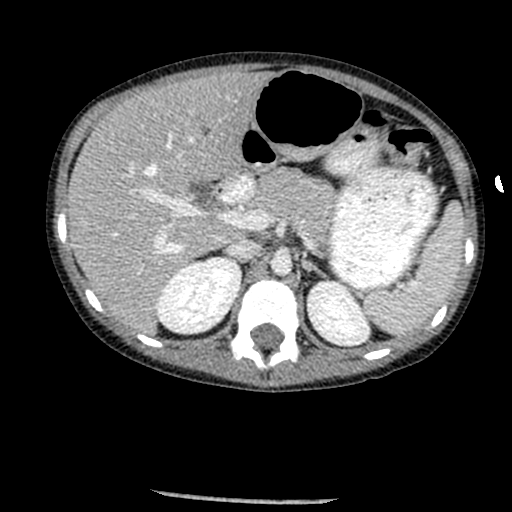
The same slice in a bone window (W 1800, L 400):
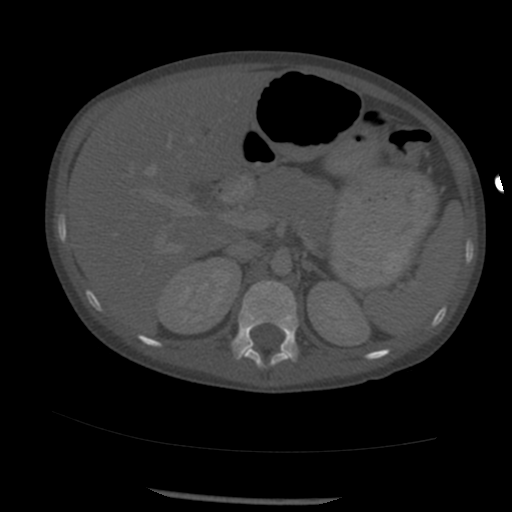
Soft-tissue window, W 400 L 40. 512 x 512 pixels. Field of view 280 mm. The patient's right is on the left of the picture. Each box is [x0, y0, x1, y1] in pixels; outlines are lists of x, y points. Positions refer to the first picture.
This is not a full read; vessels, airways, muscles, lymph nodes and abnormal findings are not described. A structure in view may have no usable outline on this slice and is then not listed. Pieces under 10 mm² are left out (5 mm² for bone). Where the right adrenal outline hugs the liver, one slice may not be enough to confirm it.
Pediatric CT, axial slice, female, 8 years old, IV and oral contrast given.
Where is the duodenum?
Outline 248,130 255,130 265,139 274,155 274,162 270,167 256,175 248,205 240,210 229,210 221,203 220,187 222,181 244,162 243,136; about 6.8 cm² on this slice.
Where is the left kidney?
Outline 322,281 335,281 341,284 357,301 369,323 369,334 366,339 351,346 339,345 328,341 316,330 308,316 306,305 310,291; about 9.0 cm² on this slice.
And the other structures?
- Liver: outline 250,72 273,72 273,75 255,98 241,135 242,164 224,175 191,175 186,180 190,196 200,206 219,214 226,221 232,238 224,245 199,253 168,276 155,302 155,334 142,333 111,313 74,253 67,204 70,178 76,162 95,125 117,105 179,82; about 91.2 cm² on this slice
- Right kidney: outline 213,257 231,258 240,268 239,286 229,309 217,324 204,331 180,333 170,329 157,313 158,299 164,285 175,272 187,264; about 14.4 cm² on this slice
- Gallbladder: outline 191,178 204,178 209,180 216,186 220,196 219,205 216,208 203,205 193,196 189,187; about 2.1 cm² on this slice
- Spinal canal: outline 265,324 270,324 274,326 282,333 280,341 273,347 268,349 259,347 255,343 251,335 253,329
- Stomach: outline 287,69 323,74 356,89 362,96 362,120 378,128 395,156 433,181 438,200 435,222 414,262 398,281 356,293 331,273 328,252 341,189 339,180 317,161 295,159 281,153 252,121 254,106 264,87; about 62.3 cm² on this slice
- Pancreas: outline 275,170 288,170 313,178 329,185 334,190 335,202 325,249 318,246 299,222 274,216 260,204 258,177; about 11.4 cm² on this slice
- Left adrenal gland: [302, 260, 328, 277]
- Spleen: outline 454,199 461,204 463,243 459,273 450,293 415,329 402,335 385,331 365,314 362,306 365,296 370,292 389,290 406,278 425,243 439,226 447,205; about 18.3 cm² on this slice
- Large intestine: outline 366,109 371,109 417,124 428,129 433,134 433,146 425,151 423,159 419,165 415,165 399,155 394,150 383,129 377,124 367,122 364,119 364,111; about 5.7 cm² on this slice
- Skeleton: [58, 214, 66, 241]; [86, 290, 101, 310]; [138, 334, 161, 346]; outline 263,280 282,282 293,295 298,324 294,334 297,348 297,356 294,361 288,358 273,365 270,363 270,359 281,350 280,347 286,335 278,326 269,321 258,324 249,331 253,342 252,348 260,355 262,361 260,366 248,357 242,356 237,359 234,355 231,343 238,333 238,314 242,308 242,300 254,284; [365, 349, 389, 359]; [432, 306, 445, 326]; [466, 240, 473, 262]
- Outer skin contour: outline 242,51 319,56 378,74 424,103 456,134 467,150 483,198 485,239 481,271 461,319 445,341 424,359 383,377 328,389 260,392 219,387 174,377 123,356 101,341 71,304 56,273 46,236 50,168 70,122 92,99 139,74 189,58